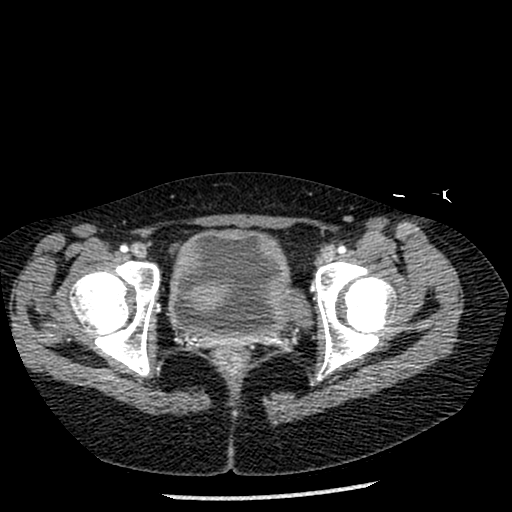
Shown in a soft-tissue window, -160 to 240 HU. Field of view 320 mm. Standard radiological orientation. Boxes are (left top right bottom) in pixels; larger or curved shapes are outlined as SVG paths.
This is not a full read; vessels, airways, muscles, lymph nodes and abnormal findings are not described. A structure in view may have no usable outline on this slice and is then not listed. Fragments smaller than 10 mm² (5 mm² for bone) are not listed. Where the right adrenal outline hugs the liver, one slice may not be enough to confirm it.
Axial CT, 12-year-old female, with intravenous and oral contrast.
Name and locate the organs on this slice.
| Organ or tissue | Where |
|---|---|
| Urinary bladder | outline M224 228L263 230L271 234L283 249L290 273V283L279 299L286 320L283 330L204 333L171 325L167 314L170 275L180 248L196 234Z; 44.1 cm² |
| Rectum | outline M221 347H226L237 352H244L248 350L250 351L251 357L245 369L240 373H233L218 363L211 356L210 351Z; 2.9 cm² |
| Uterus and cervix | outline M217 277H232L235 279L237 288L233 297L227 303L209 313H201L191 308L186 302V294L189 289L201 282Z; outline M220 334H257L266 336L267 340L265 342L249 343L237 349L229 345H217L211 343L204 337L205 335Z; 8.0 cm² |
| Gonad (ovary) | outline M288 287L299 288L305 294L311 310L314 326L312 328L299 326L291 322L286 317L281 306V298L284 291Z; 3.9 cm² |
| Right femoral head | outline M95 271L106 272L117 277L127 289L124 297L128 307L127 317L119 327L103 335L88 331L80 325L69 296L73 283L79 277Z; 11.6 cm² |
| Left femoral head | outline M369 277L378 278L387 282L393 288L396 295L395 306L390 320L383 328L376 331L358 329L352 326L346 318L345 294L347 290L357 280Z; 8.9 cm² |
| Other bones | outline M127 261L153 264L159 272V281L153 297L154 303L146 334V355L149 370L145 375L139 374L107 354L94 342L99 335L103 336L114 331L124 330L134 320L137 305L135 287L115 271L119 265Z; outline M339 261H342L346 263H351L352 264H355L356 265L361 266L363 268H365L367 270V272L363 275H360L350 280L347 283H346L337 293V297L334 303L336 319L342 325L345 326L347 328H349L354 331H357L359 333L361 334H364L367 336H370L371 337H376L378 339V342L369 351H367L365 353H363L360 356L356 358H354L345 363H343L341 365L336 367L331 371L326 373L327 370H328L330 367V365L328 362L320 373L322 377L320 379H318L317 378L318 377V375L321 372L322 366L324 363V357L325 356V344L326 342L325 341V332L324 331V327L323 326V322L321 318V313L320 312V309L319 308L318 304L313 299V296L314 294L311 291V289L312 287L317 283L316 279L317 278V275L318 274V271L319 269L322 266H325L330 263L338 262Z |
| Skin surface | outline M219 172H266L319 182L438 221L471 242L500 277L508 298L491 354L463 404L437 425L375 455L319 471L274 477L252 478L228 473L187 478L135 471L105 461L79 440L36 386L16 345L1 297V237L37 220L98 206L173 180Z |